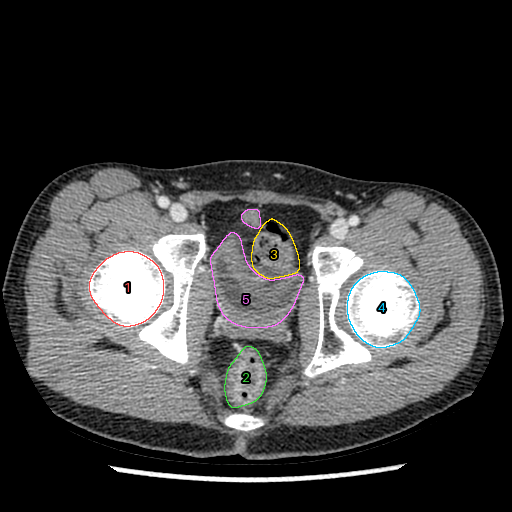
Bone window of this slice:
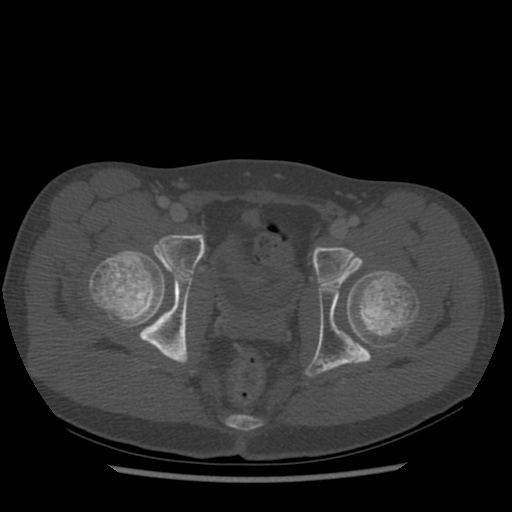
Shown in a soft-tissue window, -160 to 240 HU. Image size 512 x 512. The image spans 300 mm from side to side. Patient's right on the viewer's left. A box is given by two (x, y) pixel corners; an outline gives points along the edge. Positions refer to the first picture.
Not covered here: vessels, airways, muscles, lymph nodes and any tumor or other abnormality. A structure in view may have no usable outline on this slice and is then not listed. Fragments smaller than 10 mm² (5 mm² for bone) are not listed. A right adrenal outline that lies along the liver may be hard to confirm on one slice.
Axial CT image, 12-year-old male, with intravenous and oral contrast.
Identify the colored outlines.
1: right femoral head
2: rectum
3: large intestine
4: left femoral head
5: urinary bladder
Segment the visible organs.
The right femoral head is at outline (124, 251) (138, 252) (152, 260) (158, 266) (163, 279) (163, 295) (155, 312) (145, 321) (130, 326) (119, 325) (108, 318) (94, 302) (89, 291) (89, 281) (96, 268) (106, 258). Urinary bladder: outline (230, 232) (239, 236) (247, 263) (260, 276) (270, 280) (296, 274) (303, 277) (292, 308) (275, 325) (237, 325) (228, 320) (218, 306) (210, 257); (241, 209)-(260, 228). Rectum at (224, 346)-(266, 407). Large intestine: (251, 218)-(299, 278). The left femoral head is at outline (377, 271) (394, 272) (403, 276) (413, 288) (420, 309) (419, 316) (406, 337) (386, 347) (375, 347) (363, 341) (354, 331) (347, 314) (348, 295) (353, 285) (363, 276). Other bones: outline (198, 233) (203, 235) (205, 251) (191, 276) (186, 309) (188, 356) (187, 360) (181, 363) (170, 359) (151, 344) (140, 339) (139, 333) (173, 305) (174, 276) (154, 254) (152, 249) (154, 244) (171, 234); (225, 414)-(262, 430); outline (317, 246) (346, 248) (363, 262) (338, 288) (339, 297) (334, 310) (334, 321) (340, 330) (363, 346) (370, 353) (371, 358) (366, 362) (345, 363) (309, 376) (305, 371) (317, 347) (320, 323) (319, 284) (312, 262) (312, 254). Skin surface: outline (222, 160) (295, 162) (361, 180) (416, 184) (441, 192) (460, 204) (477, 223) (489, 244) (497, 265) (503, 303) (495, 344) (472, 390) (445, 411) (381, 441) (331, 455) (273, 461) (235, 457) (193, 459) (148, 451) (103, 439) (60, 417) (46, 402) (28, 372) (1, 298) (1, 280) (31, 205) (56, 177) (86, 164) (121, 162) (151, 168) (178, 168).